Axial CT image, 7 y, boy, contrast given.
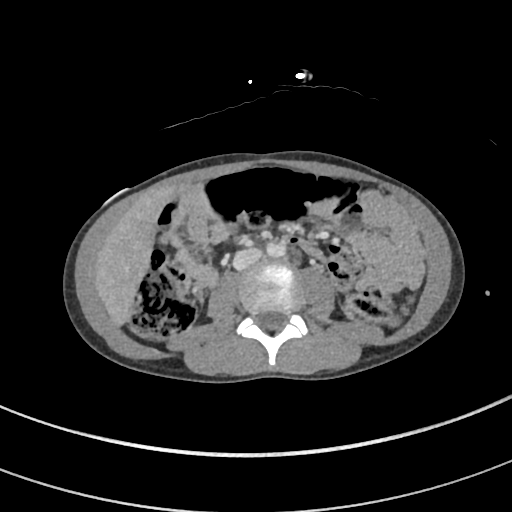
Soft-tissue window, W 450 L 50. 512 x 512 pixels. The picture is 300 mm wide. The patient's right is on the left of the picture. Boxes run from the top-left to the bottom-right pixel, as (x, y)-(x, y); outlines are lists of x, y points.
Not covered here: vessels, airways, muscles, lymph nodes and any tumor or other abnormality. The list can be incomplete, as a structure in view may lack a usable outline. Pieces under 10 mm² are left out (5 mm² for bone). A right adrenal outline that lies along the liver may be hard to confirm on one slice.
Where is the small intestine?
Outline (195, 184) (201, 185) (201, 192) (208, 207) (219, 219) (228, 236) (223, 241) (212, 245) (193, 241) (187, 231) (187, 214) (177, 226) (175, 233) (199, 264) (214, 267) (217, 270) (218, 279) (211, 288) (196, 287) (194, 279) (175, 260) (176, 248) (170, 243) (164, 245) (157, 240) (162, 233) (156, 226) (156, 217) (160, 209) (177, 193); outline (354, 182) (360, 182) (362, 190) (372, 188) (393, 196) (413, 220) (424, 249) (425, 271) (418, 288) (406, 286) (399, 292) (391, 292) (379, 285) (370, 285) (356, 290) (356, 282) (366, 271) (363, 257) (333, 230) (331, 221) (310, 212) (314, 204) (343, 197).
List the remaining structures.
- Liver: outline (174, 184) (187, 185) (166, 200) (155, 215) (147, 265) (133, 294) (127, 317) (118, 326) (112, 320) (98, 291) (98, 254) (117, 224) (138, 201) (152, 192)
- Large intestine: outline (157, 247) (164, 250) (171, 264) (182, 268) (189, 276) (190, 285) (186, 297) (197, 308) (195, 319) (185, 332) (164, 340) (140, 337) (129, 329) (127, 323) (152, 251); outline (261, 165) (339, 177) (349, 180) (351, 186) (340, 197) (312, 203) (307, 216) (299, 221) (271, 223) (260, 228) (241, 223) (238, 231) (231, 234) (210, 207) (202, 186) (214, 176); outline (284, 234) (317, 242) (326, 256) (330, 254) (326, 247) (327, 244) (338, 245) (344, 254) (354, 255) (361, 262) (362, 273) (349, 294) (355, 294) (369, 287) (379, 287) (391, 297) (396, 314) (400, 306) (406, 303) (406, 296) (413, 294) (415, 300) (409, 306) (408, 314) (402, 318) (400, 325) (393, 328) (350, 318) (343, 308) (345, 296) (333, 283) (325, 266) (299, 246) (286, 241) (282, 237)
- Bones: outline (293, 316) (298, 316) (301, 318) (305, 324) (306, 332) (299, 337) (293, 337) (283, 342) (278, 348) (275, 356) (275, 361) (272, 364) (269, 361) (269, 355) (267, 350) (258, 340) (245, 337) (237, 330) (239, 325) (244, 320) (249, 318) (266, 335) (270, 337) (275, 337) (284, 329); outline (268, 267) (284, 267) (290, 271) (291, 281) (289, 284) (288, 294) (286, 297) (280, 299) (278, 297) (278, 293) (281, 287) (273, 281) (264, 279) (263, 273)
- Skin surface: outline (294, 150) (332, 154) (363, 164) (414, 189) (444, 216) (461, 248) (464, 280) (454, 312) (434, 335) (395, 359) (342, 377) (318, 380) (265, 377) (230, 383) (187, 381) (136, 371) (106, 358) (83, 339) (64, 302) (64, 266) (79, 230) (110, 197) (193, 160) (221, 154) (269, 154)